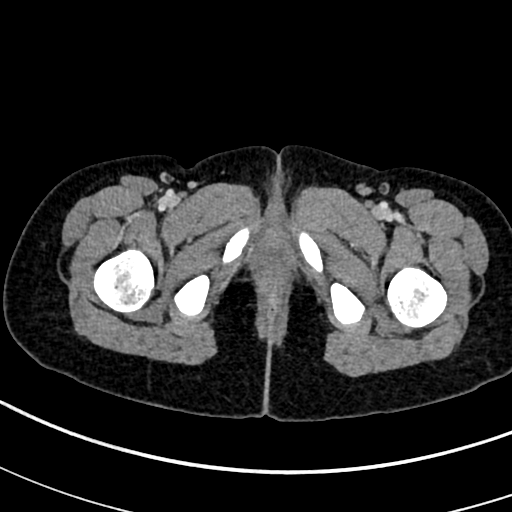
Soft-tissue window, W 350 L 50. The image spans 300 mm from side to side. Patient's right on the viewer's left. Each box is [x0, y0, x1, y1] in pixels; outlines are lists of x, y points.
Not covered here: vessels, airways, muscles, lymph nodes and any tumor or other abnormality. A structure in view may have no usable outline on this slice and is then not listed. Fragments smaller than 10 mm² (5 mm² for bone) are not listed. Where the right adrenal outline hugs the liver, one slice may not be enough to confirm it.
CT, axial slice, 10-year-old girl, contrast given.
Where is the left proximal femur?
Outline 404,268 417,268 423,271 436,280 446,294 445,307 441,313 429,323 419,327 402,323 394,314 388,300 387,291 389,284 392,278.
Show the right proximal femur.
Outline 126,250 138,250 147,258 152,269 154,284 148,298 140,307 131,311 118,311 98,296 94,289 94,275 102,263.
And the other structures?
Other bones: [174, 275, 209, 315]; outline 245,228 248,231 248,237 241,249 240,254 232,260 225,262 223,260 223,256 226,249 226,245 235,234; outline 302,233 307,234 312,239 319,250 322,263 322,268 320,271 318,271 312,266 304,256 299,243 299,238; [330, 283, 364, 324]
Outer skin contour: outline 294,145 317,148 375,168 415,167 452,176 480,190 510,219 510,375 465,395 408,411 290,424 270,419 193,417 116,399 41,366 16,343 1,318 1,280 30,216 65,177 86,166 127,156 159,154 191,164 243,146